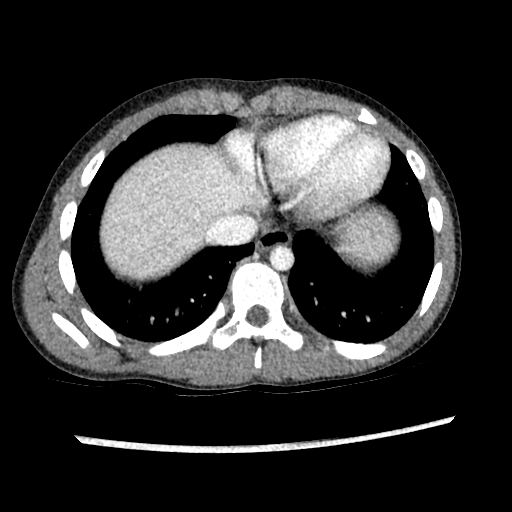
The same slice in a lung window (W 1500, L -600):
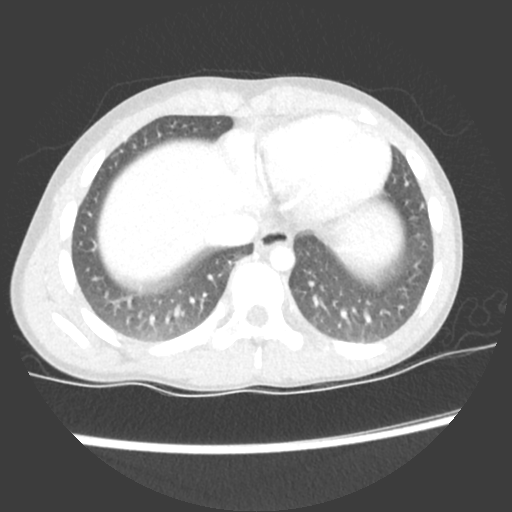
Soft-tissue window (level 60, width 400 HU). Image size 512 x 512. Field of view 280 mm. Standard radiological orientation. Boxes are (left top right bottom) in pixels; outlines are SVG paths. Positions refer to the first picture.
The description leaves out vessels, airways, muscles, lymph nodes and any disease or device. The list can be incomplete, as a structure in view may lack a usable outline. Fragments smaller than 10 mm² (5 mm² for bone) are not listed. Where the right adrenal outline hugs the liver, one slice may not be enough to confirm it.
Axial CT image, female, 9 years old, contrast-enhanced.
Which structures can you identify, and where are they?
| Structure | Location |
|---|---|
| Spinal canal | (245 304 271 327) |
| Right lung | outline M171 115L228 116L233 125L213 141H165L129 163L112 181L103 200L97 220V240L91 249L98 250L109 275L129 292L123 298L129 308L134 296L163 291L190 263L207 252L247 244L252 245V251L233 262L221 296L199 323L175 335H165L155 325L156 317L151 313L147 319L149 328L128 335L101 318L84 296L72 262V232L78 209L103 162L143 126Z with a hole M178 304L184 315L176 319L172 312Z |
| Left lung | outline M394 147L405 158L425 201L433 243L431 272L413 312L395 330L371 341L362 337L357 340L339 339L321 331L298 308L288 284L295 264L294 239L299 234L314 236L349 272L368 284H377L392 274L404 250L402 221L382 197L392 167Z with a hole M314 294L324 303L325 309L313 305L311 297Z with a hole M342 308L348 313L349 324L339 314Z with a hole M364 311L372 318L370 324L365 322Z |
| Heart | outline M326 111L339 112L376 131L389 148V166L380 189L373 196L329 219L301 225L291 220L267 192L254 184L218 142L242 123H277Z |
| Esophagus | (255 228 290 252) |
| Liver | outline M184 143L204 144L222 152L267 198L265 211H230L213 218L205 228L203 244L158 277L135 279L116 273L106 262L100 244L102 217L112 187L128 168L142 158L166 146Z; outline M366 204H374L384 208L393 219L399 233L398 242L390 256L380 265L370 269L356 267L345 260L335 247L332 232V226L338 219Z |
| Bones | outline M54 313L60 315L74 325L87 339L88 343L85 347H81L76 341L57 325L52 317V314Z; (58 253 74 293); (59 202 76 239); outline M100 151H103V159L89 183L83 186L81 184V175L84 168L89 163L90 160Z; outline M83 308L97 317L114 333L119 345H114L101 338L89 327L81 313V310Z; outline M247 263L263 264L278 275L283 288L281 314L286 325L302 337L299 348L294 350L278 339L251 335L240 337L220 349L214 346L210 335L205 342L172 354L156 355L150 352L154 346L177 338L202 324L220 303L224 306V314L216 321L211 333L223 327L235 311L232 298L235 273Z with a hole M256 303L267 308L270 316V320L260 328L244 319L247 310Z; (254 348 261 368); (334 341 385 359); (358 108 376 124); outline M408 150L414 151L422 159L424 163L425 173L421 179L417 177L408 162L406 156V152Z; outline M438 262H440L442 265V275L438 289L429 307L420 315L424 293L434 267Z; (428 197 442 231) |
| Skin surface | outline M191 78H311L335 82L381 103L424 143L453 195L459 220L461 260L455 294L447 314L417 351L387 368L349 379L293 387L260 385L201 391L152 381H94L75 377L52 365L35 349L14 312L12 279L20 250L54 173L73 146L114 108L156 86Z |